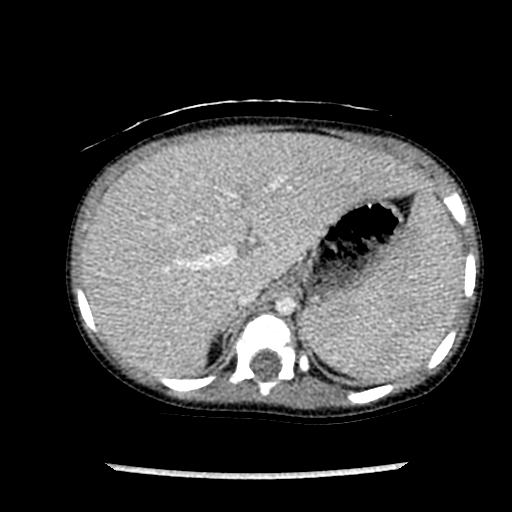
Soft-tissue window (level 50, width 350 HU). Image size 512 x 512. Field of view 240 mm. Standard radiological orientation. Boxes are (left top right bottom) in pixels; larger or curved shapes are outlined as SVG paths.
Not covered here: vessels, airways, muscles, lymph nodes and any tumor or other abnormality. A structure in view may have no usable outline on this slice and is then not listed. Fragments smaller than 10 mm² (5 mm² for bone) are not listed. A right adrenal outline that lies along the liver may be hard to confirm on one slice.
Pediatric CT, axial slice, 2 y, boy, IV contrast given.
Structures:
Vertebral canal: outline M261 350L275 352L281 360V367L279 371L271 377H260L256 375L252 370V357L254 354Z. Liver at outline M258 133H308L351 142L408 164L421 172L431 185L394 196L367 197L340 210L287 270L215 332L203 364L195 373L163 376L138 367L122 356L100 331L84 283L82 243L98 206L116 180L158 152L196 140Z. The spleen is at outline M425 188L436 196L446 211L461 249L462 283L453 321L438 345L412 369L384 379L347 375L325 362L313 349L304 332L302 314L310 306L349 296L370 278L399 241L415 198Z. The stomach is at outline M367 200H382L399 210L403 224L397 239L373 271L350 292L329 299L313 296L305 289L302 278L315 242L337 216Z. Right adrenal: (222 320 235 347). Bone: (78 291 94 328); outline M164 378L211 379L201 387L187 391H178L168 386L163 381Z; outline M261 315H271L281 320L289 330V340L284 346L291 348L294 353L293 375L288 379H280L278 375L282 368V357L276 351L268 347H263L257 350L249 359L248 366L253 376L234 383L230 379L237 367V343L242 338L247 325Z; (260 382 275 394); (300 356 307 369); (349 385 391 403); (429 332 454 367); (444 194 465 223); (464 255 475 295). Body surface (skin): outline M227 114L305 116L384 128L423 145L459 177L479 226L483 284L469 342L457 364L438 386L413 400L346 417L304 418L199 411L168 405L136 391L111 374L92 354L74 321L65 282L68 235L84 191L105 164L135 142L177 124Z.